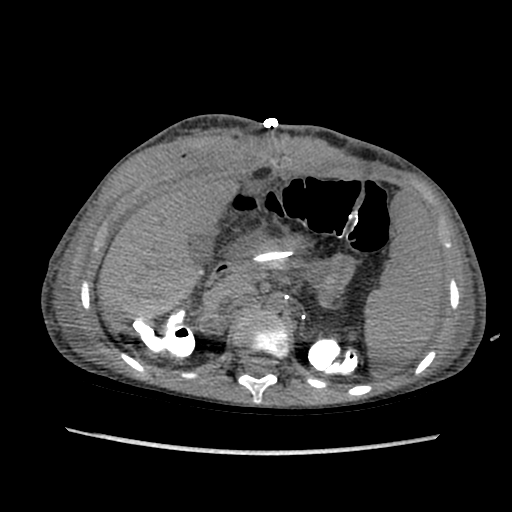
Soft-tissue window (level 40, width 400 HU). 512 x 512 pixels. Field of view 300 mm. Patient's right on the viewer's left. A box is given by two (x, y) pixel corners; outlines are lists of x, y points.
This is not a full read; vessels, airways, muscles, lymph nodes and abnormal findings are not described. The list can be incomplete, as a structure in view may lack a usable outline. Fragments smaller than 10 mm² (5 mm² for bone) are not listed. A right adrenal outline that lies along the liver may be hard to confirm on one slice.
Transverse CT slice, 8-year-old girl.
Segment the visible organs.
| Label | Position |
|---|---|
| Liver | outline (219, 179) (237, 179) (239, 182) (211, 225) (194, 230) (187, 237) (186, 252) (199, 270) (188, 292) (163, 313) (132, 318) (115, 327) (109, 325) (99, 304) (98, 283) (105, 258) (125, 220) (140, 206) (164, 193) |
| Large intestine | outline (180, 308) (183, 309) (185, 313) (184, 321) (192, 331) (195, 338) (195, 347) (191, 354) (181, 357) (166, 350) (157, 352) (150, 350) (143, 343) (141, 339) (142, 337) (153, 337) (156, 334) (156, 331) (164, 326) (166, 319); outline (296, 175) (378, 181) (388, 192) (391, 236) (387, 244) (374, 253) (359, 253) (343, 239) (314, 233) (294, 219) (265, 211) (235, 210) (230, 206) (239, 190) (264, 191); outline (327, 336) (335, 338) (348, 348) (355, 349) (360, 353) (362, 363) (356, 371) (350, 373) (326, 373) (316, 369) (313, 366) (307, 357) (308, 350) (314, 342) |
| Duodenum | outline (209, 290) (212, 291) (215, 302) (225, 319) (224, 331) (219, 335) (213, 336) (204, 334) (199, 328) (199, 320) (202, 312) (203, 295); outline (232, 260) (243, 260) (246, 263) (246, 266) (223, 273) (208, 287) (206, 285) (206, 281) (214, 266) (220, 262) |
| Pancreas | outline (243, 269) (255, 270) (259, 272) (261, 275) (255, 279) (235, 286) (229, 291) (223, 299) (217, 298) (213, 288) (214, 284) (226, 274) (236, 270) |
| Spinal canal | outline (245, 352) (260, 352) (268, 354) (275, 359) (275, 365) (268, 373) (260, 376) (252, 375) (243, 369) (240, 365) (240, 356) |
| Stomach | outline (294, 234) (297, 234) (302, 238) (306, 248) (305, 260) (299, 267) (273, 271) (260, 269) (248, 263) (248, 255) (260, 242) |
| Small intestine | outline (339, 253) (345, 253) (352, 256) (356, 261) (356, 266) (341, 295) (339, 303) (334, 308) (328, 308) (318, 303) (314, 287) (302, 275) (300, 268) (311, 258) (331, 257) |
| Spleen | outline (404, 187) (412, 189) (423, 200) (437, 231) (443, 262) (441, 304) (433, 335) (422, 354) (399, 373) (375, 380) (370, 370) (365, 330) (366, 300) (380, 280) (392, 241) (392, 200) |
| Bones | (82, 286)-(89, 305); (124, 356)-(141, 369); outline (267, 375) (272, 375) (275, 378) (275, 381) (267, 385) (263, 389) (260, 399) (256, 401) (254, 399) (252, 392) (240, 382) (240, 378) (242, 376) (250, 376) (259, 379); outline (273, 332) (281, 332) (284, 334) (284, 337) (276, 345) (279, 351) (278, 353) (258, 345) (257, 339) (261, 334) (268, 334); (310, 380)-(323, 387); (351, 386)-(368, 395); (417, 353)-(433, 371); (450, 283)-(457, 305) |
| Skin surface | outline (202, 114) (241, 116) (260, 122) (267, 128) (279, 124) (328, 128) (388, 150) (426, 174) (455, 207) (483, 278) (487, 306) (485, 330) (469, 362) (452, 377) (410, 393) (364, 405) (311, 411) (248, 409) (182, 399) (131, 387) (71, 363) (50, 338) (40, 303) (48, 264) (60, 239) (94, 189) (129, 152) (165, 128) |